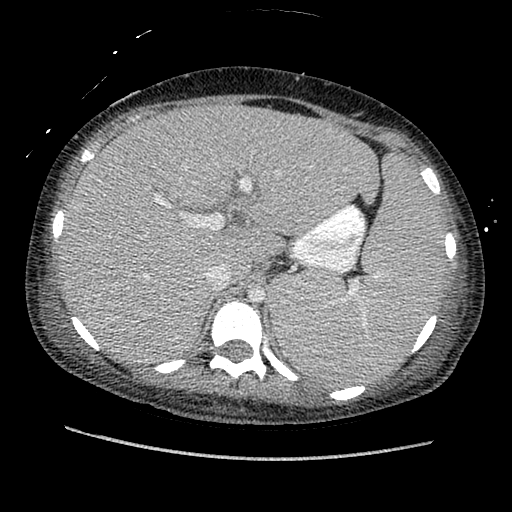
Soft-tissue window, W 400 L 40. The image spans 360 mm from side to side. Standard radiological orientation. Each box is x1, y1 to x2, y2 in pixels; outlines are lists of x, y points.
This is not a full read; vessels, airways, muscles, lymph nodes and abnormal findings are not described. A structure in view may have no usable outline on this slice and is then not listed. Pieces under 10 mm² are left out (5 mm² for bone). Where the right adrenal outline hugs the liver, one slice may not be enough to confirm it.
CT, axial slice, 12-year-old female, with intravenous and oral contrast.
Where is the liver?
Outline [202, 105, 241, 105, 304, 116, 355, 136, 377, 158, 377, 200, 374, 205, 368, 205, 361, 196, 357, 196, 340, 205, 295, 235, 272, 258, 244, 272, 211, 302, 202, 319, 197, 340, 185, 354, 168, 361, 128, 357, 100, 343, 68, 301, 59, 263, 66, 213, 82, 172, 116, 135, 150, 116].
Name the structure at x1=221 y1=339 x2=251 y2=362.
Spinal canal.
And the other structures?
- Spleen: outline [390, 149, 399, 150, 409, 157, 439, 209, 445, 231, 445, 269, 439, 294, 413, 345, 390, 370, 349, 381, 308, 377, 290, 363, 278, 343, 269, 315, 270, 285, 279, 275, 300, 270, 315, 270, 340, 277, 350, 277, 358, 271, 364, 243, 380, 208, 384, 183, 381, 164]
- Stomach: outline [348, 203, 355, 205, 362, 212, 367, 223, 359, 257, 348, 272, 338, 275, 287, 257, 286, 248, 293, 240]
- Skeleton: x1=52 y1=211 x2=64 y2=237; outline [73, 317, 77, 318, 93, 337, 98, 345, 97, 349, 91, 346, 81, 337, 74, 327, 72, 321]; x1=82 y1=150 x2=93 y2=161; outline [179, 359, 183, 360, 184, 362, 177, 369, 171, 372, 162, 373, 155, 368, 160, 364]; outline [236, 301, 256, 311, 259, 317, 262, 333, 259, 343, 259, 354, 265, 366, 265, 372, 261, 378, 253, 370, 245, 371, 234, 377, 223, 368, 212, 368, 210, 366, 210, 362, 216, 355, 235, 364, 253, 355, 253, 348, 242, 339, 226, 339, 217, 346, 212, 338, 212, 328, 217, 313, 226, 304]; outline [264, 342, 265, 346, 272, 354, 297, 377, 296, 379, 288, 379, 271, 364, 270, 360, 265, 355, 263, 350]; outline [360, 385, 363, 386, 363, 391, 351, 398, 345, 400, 337, 400, 330, 395, 337, 390, 342, 390, 348, 387]; outline [432, 316, 435, 316, 436, 321, 431, 333, 417, 349, 412, 351, 418, 337, 428, 320]; outline [427, 168, 429, 168, 435, 175, 438, 182, 439, 191, 437, 193, 435, 193, 428, 186, 421, 174, 421, 172]; x1=446 y1=233 x2=456 y2=258
- Outer skin contour: outline [227, 66, 307, 74, 370, 96, 414, 124, 452, 170, 479, 230, 485, 291, 479, 322, 471, 339, 449, 376, 434, 390, 399, 405, 323, 423, 212, 423, 172, 415, 108, 393, 63, 369, 41, 345, 26, 304, 26, 260, 38, 200, 59, 153, 89, 120, 117, 100, 174, 76]